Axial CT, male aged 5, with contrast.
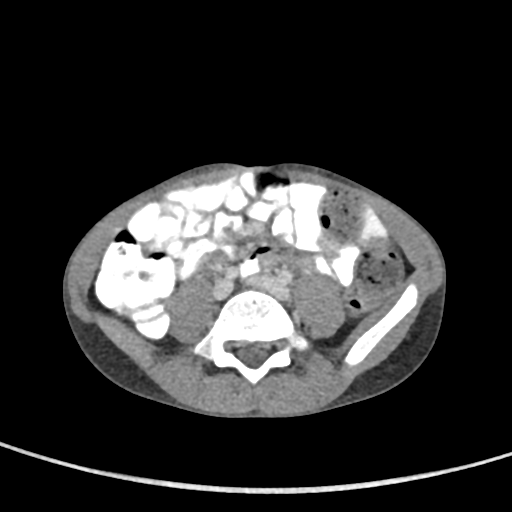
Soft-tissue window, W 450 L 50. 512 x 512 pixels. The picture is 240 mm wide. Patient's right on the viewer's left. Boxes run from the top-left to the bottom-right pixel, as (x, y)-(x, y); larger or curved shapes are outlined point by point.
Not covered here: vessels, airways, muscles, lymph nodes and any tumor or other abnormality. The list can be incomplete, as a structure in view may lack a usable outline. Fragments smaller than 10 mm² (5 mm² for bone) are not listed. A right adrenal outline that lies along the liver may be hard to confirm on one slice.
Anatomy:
Small intestine: outline (244, 171) (253, 172) (253, 183) (259, 194) (267, 187) (288, 188) (294, 180) (325, 185) (327, 188) (317, 208) (328, 213) (328, 235) (340, 247) (351, 244) (360, 233) (364, 203) (379, 215) (392, 240) (384, 237) (364, 239) (355, 260) (353, 280) (347, 285) (341, 285) (319, 272) (286, 264) (278, 264) (269, 273) (242, 278) (238, 267) (230, 265) (215, 281) (193, 276) (167, 297) (159, 298) (140, 276) (139, 241) (127, 222) (131, 214) (171, 190); 42.8 cm². Large intestine: outline (123, 227) (127, 227) (137, 240) (136, 266) (141, 281) (169, 315) (167, 332) (160, 339) (146, 337) (131, 322) (118, 316) (100, 301) (95, 290) (96, 275) (106, 249) (114, 234); (254, 170)-(290, 192); (319, 187)-(362, 245); outline (370, 239) (388, 240) (396, 246) (403, 261) (404, 277) (400, 285) (384, 301) (368, 313) (353, 318) (346, 309) (344, 289) (354, 281) (355, 265) (362, 245); 22.0 cm². The bones are at outline (250, 290) (273, 298) (290, 319) (293, 334) (306, 342) (306, 345) (300, 348) (293, 345) (287, 337) (269, 341) (224, 341) (223, 350) (251, 369) (257, 369) (276, 352) (289, 348) (290, 362) (285, 366) (270, 367) (254, 383) (236, 367) (218, 366) (211, 358) (194, 350) (210, 332) (227, 302) (234, 296); outline (411, 284) (414, 285) (417, 291) (415, 305) (385, 333) (361, 361) (350, 365) (345, 359) (352, 346) (363, 334) (388, 313) (407, 287). The skin surface is at outline (217, 162) (251, 166) (302, 163) (320, 167) (383, 196) (425, 228) (443, 258) (445, 296) (433, 345) (409, 376) (375, 396) (317, 413) (281, 418) (218, 417) (132, 393) (93, 365) (78, 344) (64, 307) (64, 274) (77, 244) (99, 219) (128, 198) (184, 170).